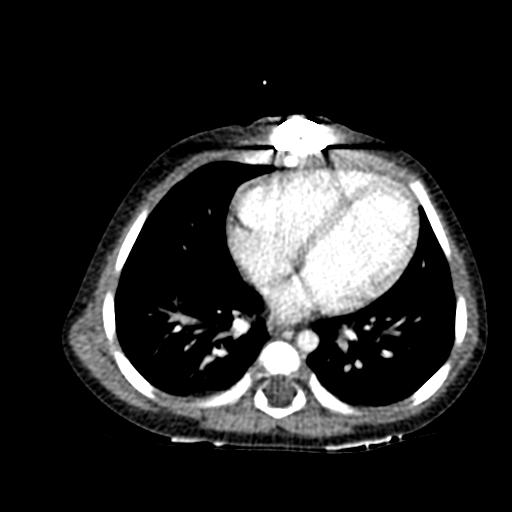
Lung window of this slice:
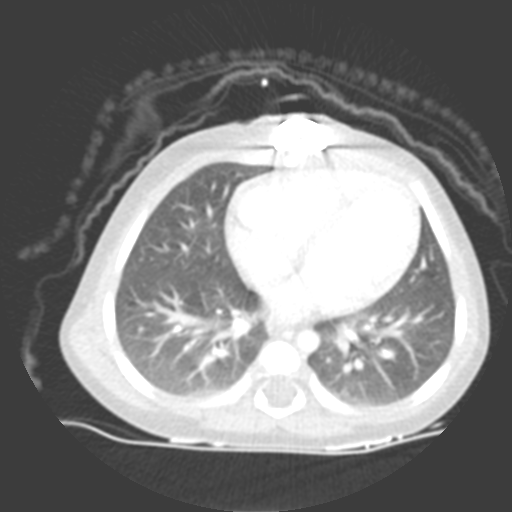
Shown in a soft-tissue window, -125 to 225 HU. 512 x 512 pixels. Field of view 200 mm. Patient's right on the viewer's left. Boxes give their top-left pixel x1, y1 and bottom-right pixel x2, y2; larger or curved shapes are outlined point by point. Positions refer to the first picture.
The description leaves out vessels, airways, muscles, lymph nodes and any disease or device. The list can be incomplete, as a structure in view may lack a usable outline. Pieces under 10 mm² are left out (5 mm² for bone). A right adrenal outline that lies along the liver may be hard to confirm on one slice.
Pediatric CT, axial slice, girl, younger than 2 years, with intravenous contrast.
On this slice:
Right lung: outline [218, 160, 272, 168, 236, 189, 225, 224, 231, 258, 241, 278, 263, 302, 262, 315, 268, 338, 251, 365, 230, 386, 201, 394, 174, 395, 149, 382, 123, 351, 116, 331, 116, 289, 128, 255, 159, 201, 195, 169] with a hole [237, 316, 251, 319, 250, 326, 242, 333, 231, 329, 231, 323]. The heart is at outline [334, 167, 376, 171, 401, 182, 412, 194, 416, 205, 416, 242, 401, 273, 368, 303, 324, 317, 290, 313, 260, 295, 234, 261, 227, 236, 230, 204, 236, 191, 258, 176, 284, 170]. Esophagus: x1=267 y1=319 x2=293 y2=334. The spinal canal is at x1=268 y1=379 x2=291 y2=402. Left lung at outline [422, 214, 447, 264, 453, 292, 453, 339, 446, 357, 416, 389, 392, 401, 375, 402, 345, 390, 331, 389, 308, 363, 308, 357, 322, 341, 315, 325, 325, 320, 339, 321, 330, 339, 345, 359, 350, 345, 360, 343, 361, 333, 371, 335, 375, 343, 383, 337, 399, 337, 403, 333, 402, 326, 407, 321, 405, 315, 396, 320, 388, 315, 383, 319, 388, 324, 379, 328, 377, 317, 366, 314, 364, 310, 389, 291, 408, 267, 418, 247] with a hole [382, 347, 391, 349, 394, 357, 381, 358, 376, 352] with a hole [357, 357, 363, 361, 363, 368, 343, 374, 342, 364]. Bones: x1=67 y1=462 x2=84 y2=480; x1=103 y1=294 x2=114 y2=339; outline [115, 352, 119, 352, 149, 384, 152, 388, 150, 392, 153, 396, 152, 397, 138, 390, 126, 378, 118, 365, 114, 354]; outline [144, 211, 145, 217, 141, 227, 121, 267, 117, 270, 116, 262, 120, 248, 131, 227]; x1=205 y1=377 x2=248 y2=405; x1=254 y1=390 x2=305 y2=418; x1=259 y1=342 x2=299 y2=375; outline [313, 375, 315, 375, 317, 382, 323, 389, 339, 402, 345, 405, 351, 411, 344, 413, 323, 405, 316, 397, 312, 390, 312, 387, 306, 382]; outline [415, 182, 418, 182, 423, 188, 429, 202, 438, 217, 448, 243, 449, 254, 446, 254, 442, 247, 423, 205, 410, 185]; x1=414 y1=364 x2=449 y2=404; x1=456 y1=297 x2=466 y2=342. The skin surface is at outline [278, 112, 297, 112, 323, 118, 380, 138, 415, 157, 432, 174, 449, 200, 479, 267, 488, 314, 488, 342, 481, 364, 463, 393, 445, 412, 398, 443, 337, 454, 216, 450, 198, 443, 176, 445, 106, 407, 79, 380, 62, 351, 62, 324, 94, 250, 122, 198, 148, 164, 186, 136]; x1=66 y1=461 x2=85 y2=481.